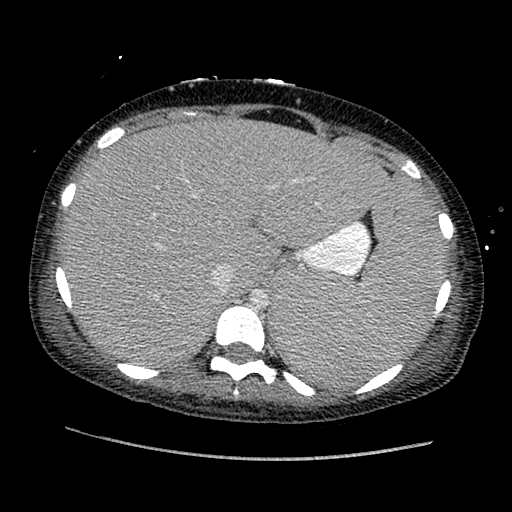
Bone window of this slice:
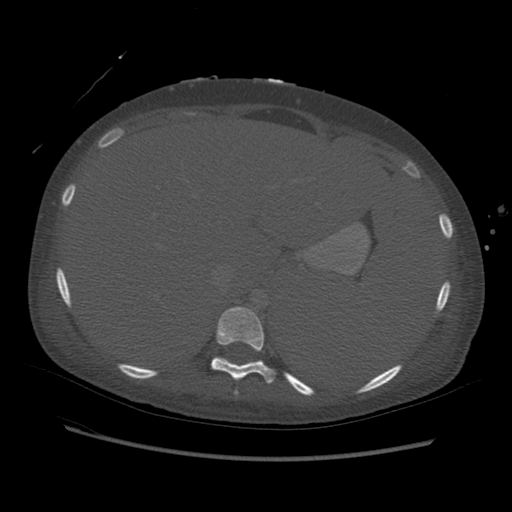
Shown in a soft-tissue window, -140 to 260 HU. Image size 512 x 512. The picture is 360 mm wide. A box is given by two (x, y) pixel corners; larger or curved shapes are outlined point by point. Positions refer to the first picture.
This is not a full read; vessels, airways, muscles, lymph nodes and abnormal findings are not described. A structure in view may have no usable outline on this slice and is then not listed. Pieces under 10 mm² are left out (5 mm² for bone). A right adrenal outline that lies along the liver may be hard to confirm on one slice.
Axial CT image, girl, 12 years old, IV and oral contrast given.
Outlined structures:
| Organ or tissue | Where |
|---|---|
| Liver | outline (218, 118) (256, 120) (294, 128) (341, 150) (376, 160) (385, 168) (392, 182) (392, 229) (379, 243) (372, 220) (363, 214) (309, 245) (286, 249) (245, 294) (223, 309) (209, 338) (194, 355) (166, 367) (124, 361) (91, 339) (80, 324) (70, 299) (64, 274) (63, 242) (76, 191) (96, 159) (124, 138) (165, 124) |
| Spinal canal | (228, 342)-(252, 364) |
| Spleen | outline (397, 173) (410, 179) (425, 196) (441, 234) (443, 270) (431, 315) (412, 346) (395, 363) (351, 387) (319, 387) (293, 373) (271, 341) (268, 313) (276, 284) (284, 274) (294, 270) (358, 276) (374, 249) (394, 232) (396, 204) (393, 178) |
| Esophagus | (276, 256)-(292, 270) |
| Stomach | outline (355, 221) (361, 221) (367, 228) (371, 246) (357, 274) (345, 274) (318, 268) (299, 268) (297, 266) (294, 254) (298, 250) (317, 243) |
| Skeleton | outline (59, 267) (63, 271) (71, 307) (69, 307) (65, 303) (57, 286) (56, 271); (61, 184)-(76, 206); outline (116, 128) (120, 128) (123, 130) (123, 134) (109, 145) (102, 148) (99, 147) (99, 140) (109, 131); (118, 363)-(157, 379); outline (217, 356) (225, 358) (228, 361) (238, 365) (244, 364) (249, 361) (261, 360) (266, 366) (271, 368) (275, 372) (273, 381) (267, 383) (264, 377) (257, 372) (248, 373) (238, 380) (236, 380) (225, 371) (212, 369) (210, 365) (211, 361) (214, 357); (216, 306)-(264, 351); outline (284, 372) (291, 374) (309, 386) (314, 392) (308, 396) (300, 393) (287, 381); outline (398, 364) (401, 365) (400, 370) (389, 381) (371, 390) (360, 393) (356, 392) (372, 378); (402, 161)-(419, 177); outline (446, 281) (448, 281) (450, 285) (450, 291) (447, 301) (445, 305) (437, 313) (435, 313) (435, 305) (439, 289) (442, 284); (438, 213)-(453, 238) |
| Outer skin contour | outline (198, 78) (274, 79) (342, 98) (396, 123) (434, 158) (467, 208) (481, 247) (483, 268) (481, 316) (463, 362) (450, 381) (417, 399) (336, 421) (296, 425) (237, 423) (191, 417) (125, 399) (80, 379) (46, 352) (30, 315) (28, 277) (38, 214) (54, 170) (76, 140) (117, 107) (154, 90) |